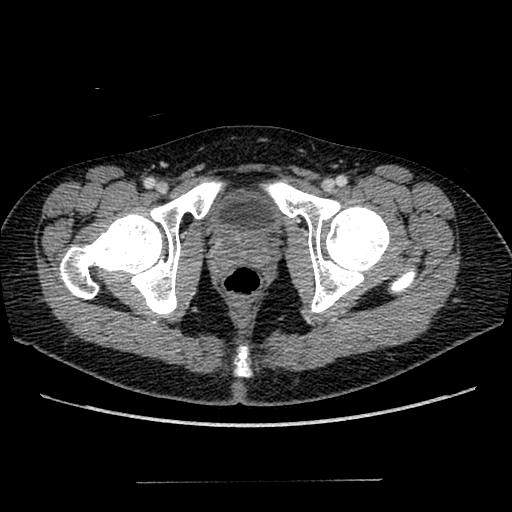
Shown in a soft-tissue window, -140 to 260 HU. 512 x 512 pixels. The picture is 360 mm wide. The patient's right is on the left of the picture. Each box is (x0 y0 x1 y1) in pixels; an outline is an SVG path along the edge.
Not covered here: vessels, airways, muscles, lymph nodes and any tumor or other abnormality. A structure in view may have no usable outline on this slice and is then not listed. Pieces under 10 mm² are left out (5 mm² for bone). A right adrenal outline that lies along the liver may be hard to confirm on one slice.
CT, axial slice, 15-year-old male, with intravenous and oral contrast.
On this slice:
[{"structure": "right proximal femur", "location": ["outline M128 215L145 217L157 228L160 249L156 260L136 273L123 269H107L91 263L86 269L91 280L99 286L98 292L90 299L74 294L61 273V264L66 254L76 246L91 245L114 221Z"]},
{"structure": "urinary bladder", "location": ["outline M238 188L252 189L267 195L279 211L281 217L280 226L274 231L265 234L230 232L212 226L210 222L211 214L216 203L225 194Z"]},
{"structure": "prostate", "location": ["outline M231 236L248 237L268 242L273 245L272 255L267 261L263 262L248 258H238L221 263L217 261L214 257V248L220 241Z"]},
{"structure": "rectum", "location": ["outline M239 262H248L252 264L262 275L263 287L261 291L256 295L248 297L233 296L225 292L222 288L221 279L224 272Z"]},
{"structure": "left femoral head", "location": ["outline M353 207L365 208L377 214L388 232V243L384 251L370 267L363 270H353L340 265L332 258L327 248V237L332 221L339 213Z", "outline M410 275L412 277L411 282L407 287L402 290H395L393 288V283L396 279Z"]},
{"structure": "other bones", "location": ["outline M204 182L219 184V188L202 217L198 219L191 212L185 211L180 218L177 228L180 255L174 290L176 306L167 314H159L152 311L140 294L141 292L131 282L132 277L137 273L155 266L161 259L165 263L168 260L170 248L166 231L150 215L151 210L169 203Z", "outline M243 346L246 348L247 356L245 358V362L247 364L250 374L246 376L237 374L236 369L238 366L235 363L238 362L240 359L238 357V354L240 352V348Z", "outline M276 183L287 184L305 193L336 201L340 205L332 216L322 220L319 232L321 257L325 261L358 271L363 276V280L321 312L311 310L316 284L308 245L310 230L307 220L299 213L291 218L280 209L268 189Z"]},
{"structure": "skin surface", "location": ["outline M221 126H275L336 144L384 152L420 164L457 184L477 202L510 244V295L499 324L422 366L370 389L320 403L279 409L200 407L136 395L85 376L20 342L12 331L1 295L0 272L1 223L19 198L40 179L66 166L142 150Z"]}]